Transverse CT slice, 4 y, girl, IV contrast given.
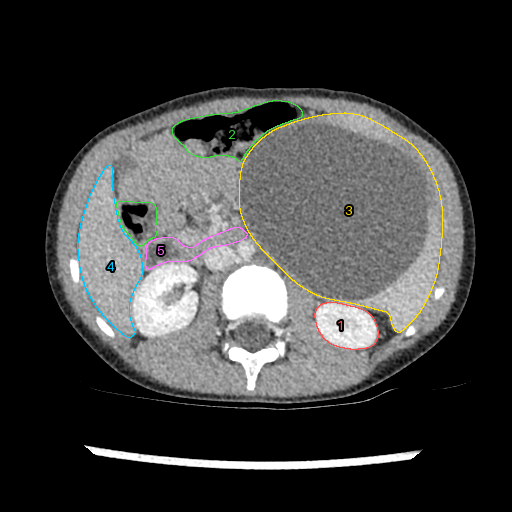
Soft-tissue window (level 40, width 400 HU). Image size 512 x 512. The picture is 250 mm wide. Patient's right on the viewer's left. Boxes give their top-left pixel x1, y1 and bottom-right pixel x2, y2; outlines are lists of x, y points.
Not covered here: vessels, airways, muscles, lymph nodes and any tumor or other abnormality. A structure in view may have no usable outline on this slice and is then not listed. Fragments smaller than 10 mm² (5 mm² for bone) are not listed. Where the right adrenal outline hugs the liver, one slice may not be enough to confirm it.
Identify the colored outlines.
1: left kidney
2: large bowel
3: spleen
4: liver
5: duodenum
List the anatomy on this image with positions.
Liver: outline [107, 165, 112, 167, 112, 189, 119, 224, 136, 246, 142, 262, 142, 274, 129, 302, 129, 316, 135, 330, 131, 337, 117, 330, 95, 306, 84, 286, 78, 260, 77, 242, 82, 216, 89, 195]
Small bowel: outline [168, 127, 171, 137, 188, 155, 199, 159, 227, 157, 239, 163, 236, 207, 240, 223, 224, 227, 221, 204, 217, 200, 206, 208, 209, 216, 206, 229, 183, 225, 173, 233, 159, 235, 158, 206, 154, 201, 116, 198, 116, 170, 132, 170, 138, 166, 132, 155, 124, 155, 123, 152, 137, 140]
Large bowel: x1=116 y1=201 x2=156 y2=246; outline [272, 100, 288, 101, 297, 105, 302, 111, 302, 116, 268, 130, 253, 143, 241, 161, 227, 155, 210, 157, 193, 155, 172, 134, 172, 127, 182, 120, 237, 112]
Gallbladder: x1=119 y1=157 x2=135 y2=168
Right kidney: outline [176, 263, 193, 267, 197, 270, 198, 277, 195, 281, 169, 288, 164, 293, 163, 299, 168, 304, 172, 304, 186, 291, 194, 290, 198, 295, 195, 315, 190, 323, 169, 333, 158, 336, 144, 335, 138, 329, 132, 312, 136, 291, 142, 280, 153, 270, 160, 266]
Duodenum: outline [233, 227, 242, 228, 247, 233, 246, 237, 233, 243, 211, 247, 188, 261, 167, 261, 150, 269, 147, 269, 145, 266, 146, 245, 151, 240, 161, 237, 173, 237, 183, 245, 192, 247, 210, 236]
Pancreas: x1=179 y1=227 x2=199 y2=245
Spleen: outline [344, 112, 370, 118, 411, 143, 429, 166, 439, 190, 442, 237, 437, 274, 420, 312, 400, 332, 394, 330, 385, 311, 321, 297, 297, 284, 255, 242, 240, 213, 242, 163, 262, 137, 297, 120]
Left kidney: x1=314 y1=302 x2=378 y2=349
Bone: x1=70 y1=259 x2=79 y2=281; x1=96 y1=317 x2=113 y2=336; outline [251, 265, 266, 267, 274, 271, 284, 283, 287, 297, 286, 312, 276, 322, 271, 321, 262, 313, 230, 319, 223, 310, 222, 292, 224, 283, 234, 272]; outline [279, 341, 283, 342, 284, 344, 283, 354, 279, 354, 274, 360, 265, 362, 261, 366, 255, 378, 254, 388, 252, 390, 249, 390, 247, 388, 248, 379, 244, 367, 240, 362, 230, 359, 228, 351, 231, 347, 240, 347, 250, 353, 255, 353, 268, 347, 274, 348]; x1=406 y1=326 x2=414 y2=335; x1=435 y1=288 x2=443 y2=298
Body surface (skin): outline [226, 87, 266, 90, 325, 88, 373, 98, 400, 111, 430, 133, 450, 154, 463, 178, 475, 235, 473, 274, 463, 308, 451, 328, 434, 346, 366, 391, 340, 399, 294, 404, 203, 401, 156, 393, 133, 383, 108, 365, 71, 325, 54, 296, 46, 266, 46, 227, 55, 192, 76, 154, 99, 132, 124, 118, 181, 96]